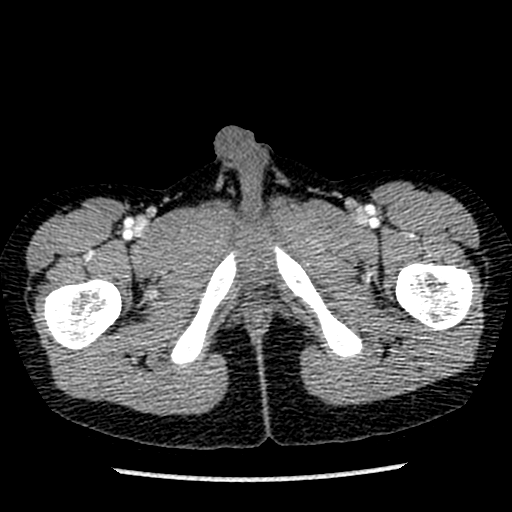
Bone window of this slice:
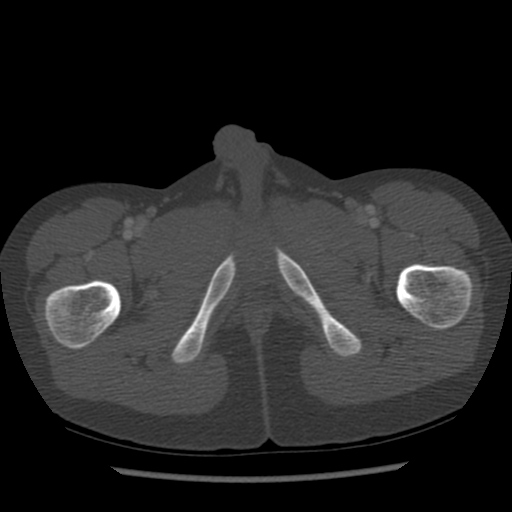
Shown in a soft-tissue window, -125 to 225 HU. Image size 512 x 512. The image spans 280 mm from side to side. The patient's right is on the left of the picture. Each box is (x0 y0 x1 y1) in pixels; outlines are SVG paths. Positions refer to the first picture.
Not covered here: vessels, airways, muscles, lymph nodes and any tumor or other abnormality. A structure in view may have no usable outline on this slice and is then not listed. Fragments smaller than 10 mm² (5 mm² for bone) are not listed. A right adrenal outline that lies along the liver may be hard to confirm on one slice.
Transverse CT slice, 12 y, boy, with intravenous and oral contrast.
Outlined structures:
[{"structure": "rectum", "location": ["(249 301 267 325)"]},
{"structure": "right proximal femur", "location": ["outline M94 280L108 282L116 288L120 298L119 314L88 344L81 347L65 346L56 339L48 327L44 314L46 300L51 293L64 286L82 285Z"]},
{"structure": "left proximal femur", "location": ["outline M415 264L431 267L451 266L463 271L468 277L469 304L463 316L453 325L445 329L427 325L413 316L398 300L396 285L400 272Z"]},
{"structure": "other bones", "location": ["outline M231 253L235 262V274L225 295L213 310L205 331L200 352L191 361L181 364L176 363L171 356L173 349L198 312L201 300L214 271Z", "outline M276 247L302 268L326 309L361 341V349L358 353L344 357L333 351L327 344L318 315L307 302L294 293L280 273L276 259Z"]},
{"structure": "skin surface", "location": ["outline M228 127L242 128L280 154L331 178L398 168L439 172L465 184L491 209L510 233V298L489 359L471 393L459 407L423 425L359 441L315 446L266 444L247 449L193 451L142 445L103 435L68 421L47 403L22 359L1 298V245L35 204L60 190L93 183L157 188L175 182L209 159L216 137Z"]}]